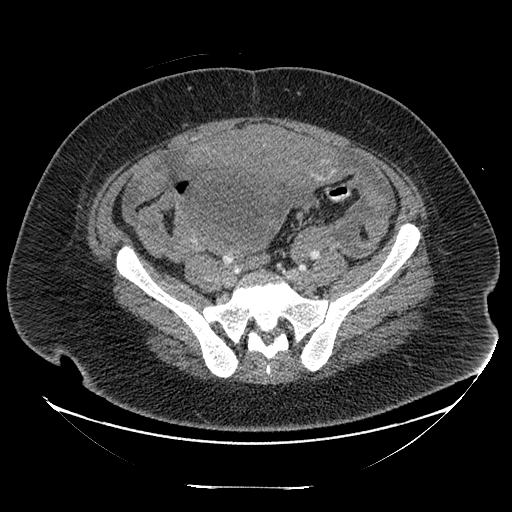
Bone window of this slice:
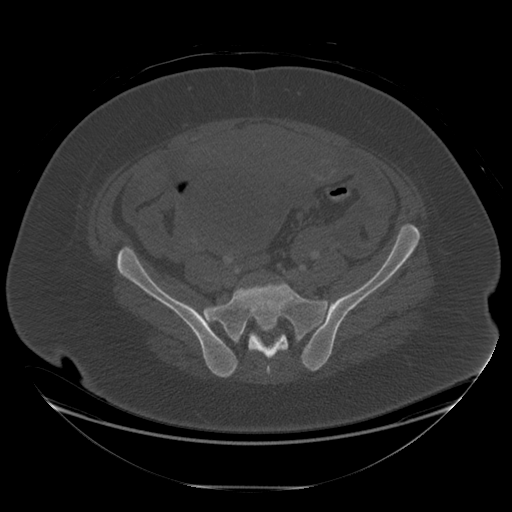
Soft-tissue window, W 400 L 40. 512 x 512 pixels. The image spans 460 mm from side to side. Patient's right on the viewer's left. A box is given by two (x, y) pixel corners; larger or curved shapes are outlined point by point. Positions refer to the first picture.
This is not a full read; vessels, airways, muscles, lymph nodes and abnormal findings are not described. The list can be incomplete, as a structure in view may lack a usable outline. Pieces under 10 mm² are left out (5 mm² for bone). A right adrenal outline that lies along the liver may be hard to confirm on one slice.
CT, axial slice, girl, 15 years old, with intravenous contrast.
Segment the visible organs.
[{"structure": "small intestine", "location": ["(173, 178)-(190, 195)"]},
{"structure": "urinary bladder", "location": ["outline (215, 170) (256, 176) (278, 190) (278, 217) (272, 233) (266, 239) (255, 243) (232, 241) (213, 233) (200, 222) (191, 204) (191, 192) (202, 177)"]},
{"structure": "large intestine", "location": ["(326, 184)-(350, 203)"]},
{"structure": "bones", "location": ["outline (406, 224) (413, 225) (420, 233) (413, 251) (389, 279) (347, 313) (336, 332) (332, 352) (315, 370) (305, 366) (301, 356) (318, 326) (297, 341) (295, 327) (280, 315) (276, 324) (267, 331) (250, 316) (237, 342) (219, 321) (210, 321) (210, 328) (237, 360) (230, 375) (224, 377) (213, 373) (206, 364) (198, 338) (184, 320) (124, 276) (117, 267) (119, 251) (125, 246) (130, 248) (150, 278) (164, 292) (203, 317) (206, 307) (225, 304) (238, 288) (269, 283) (287, 284) (301, 297) (326, 300) (329, 305) (359, 288) (378, 271) (401, 227)", "outline (253, 332) (260, 338) (266, 346) (273, 344) (274, 341) (281, 334) (284, 334) (288, 342) (288, 347) (285, 350) (279, 350) (272, 357) (268, 358) (261, 351) (250, 350) (248, 348) (249, 334)", "(266, 366)-(270, 372)"]},
{"structure": "skin surface", "location": ["outline (279, 66) (333, 72) (391, 96) (417, 115) (451, 153) (480, 200) (498, 244) (499, 275) (487, 302) (497, 331) (492, 354) (480, 373) (467, 383) (373, 419) (327, 431) (290, 433) (298, 435) (219, 435) (171, 427) (124, 411) (90, 392) (70, 361) (44, 359) (21, 339) (15, 329) (7, 305) (7, 273) (30, 199) (65, 138) (90, 113) (119, 94) (151, 80) (188, 70) (221, 67) (257, 70)"]}]